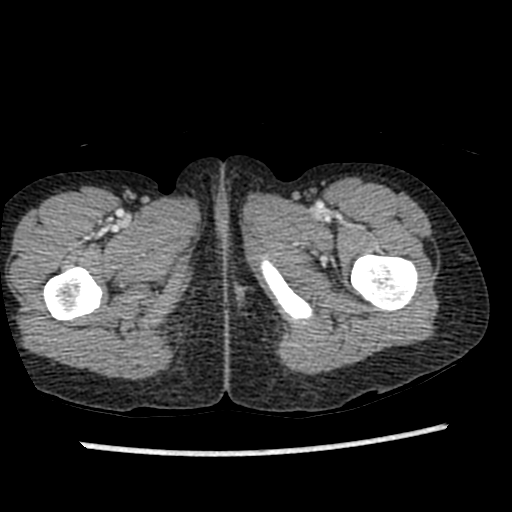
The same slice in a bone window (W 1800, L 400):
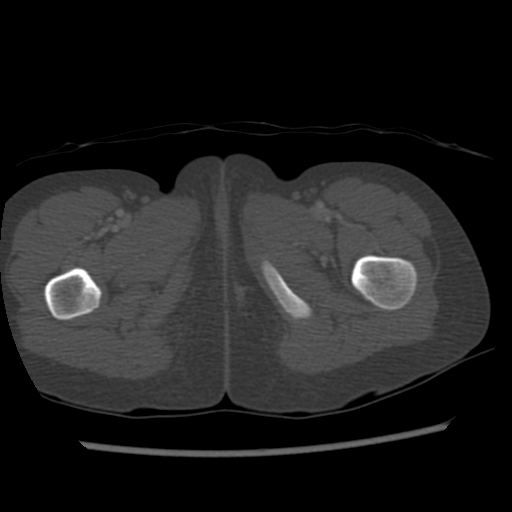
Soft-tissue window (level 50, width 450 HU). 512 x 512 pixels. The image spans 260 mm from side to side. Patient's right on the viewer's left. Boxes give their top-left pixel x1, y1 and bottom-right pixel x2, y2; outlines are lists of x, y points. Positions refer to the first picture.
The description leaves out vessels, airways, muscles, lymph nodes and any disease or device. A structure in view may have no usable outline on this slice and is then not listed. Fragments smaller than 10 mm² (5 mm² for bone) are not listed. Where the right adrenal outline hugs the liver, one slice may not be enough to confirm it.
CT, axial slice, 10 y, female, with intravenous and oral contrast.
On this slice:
Upper right femur at x1=44 y1=268 x2=101 y2=319. The upper left femur is at outline [367, 254, 398, 257, 413, 266, 416, 273, 415, 287, 410, 298, 401, 308, 384, 309, 367, 300, 352, 285, 351, 275, 354, 264, 360, 257]. The remaining bones are at outline [264, 261, 269, 262, 277, 270, 291, 290, 309, 306, 311, 312, 308, 317, 295, 319, 285, 311, 278, 302, 264, 277, 262, 271, 262, 264]. The body surface (skin) is at outline [227, 156, 253, 158, 283, 177, 293, 177, 323, 164, 367, 162, 398, 168, 422, 181, 457, 220, 483, 274, 489, 312, 485, 331, 478, 343, 447, 369, 390, 391, 366, 395, 324, 413, 266, 413, 228, 402, 195, 409, 104, 413, 76, 407, 43, 391, 32, 379, 22, 359, 1, 299, 1, 213, 11, 198, 30, 183, 46, 176, 85, 170, 125, 170, 166, 186, 196, 160].